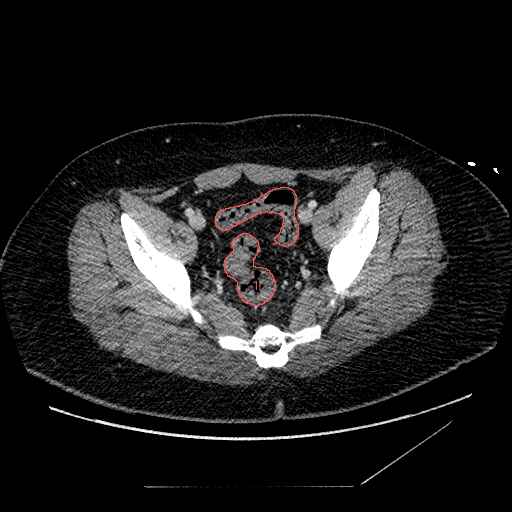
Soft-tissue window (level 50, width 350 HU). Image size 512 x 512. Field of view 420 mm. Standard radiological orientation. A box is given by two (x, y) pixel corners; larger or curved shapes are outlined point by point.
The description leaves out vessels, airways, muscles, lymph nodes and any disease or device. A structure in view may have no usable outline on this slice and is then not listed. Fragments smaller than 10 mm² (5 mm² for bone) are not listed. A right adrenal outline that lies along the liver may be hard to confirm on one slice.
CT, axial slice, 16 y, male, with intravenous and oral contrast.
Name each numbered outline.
1: large bowel
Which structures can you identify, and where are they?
Large bowel: outline (280, 187) (288, 187) (296, 195) (294, 216) (298, 224) (298, 235) (291, 245) (284, 246) (276, 243) (274, 240) (283, 222) (282, 216) (278, 213) (261, 212) (226, 230) (221, 230) (216, 226) (215, 216) (218, 211) (245, 204) (272, 189); outline (242, 233) (247, 233) (258, 241) (259, 251) (253, 260) (253, 265) (269, 270) (275, 281) (273, 294) (262, 304) (254, 305) (244, 302) (238, 293) (237, 282) (227, 275) (224, 270) (224, 260) (233, 250) (231, 243) (234, 238); area 30.7 cm². Bone at outline (124, 214) (137, 224) (158, 251) (178, 260) (185, 268) (189, 279) (189, 304) (184, 309) (160, 292) (135, 264) (122, 229) (121, 218); (193, 312)-(199, 321); outline (262, 326) (273, 326) (288, 334) (294, 334) (306, 328) (317, 326) (319, 328) (319, 335) (309, 341) (297, 343) (288, 352) (287, 360) (282, 365) (268, 367) (261, 366) (257, 362) (255, 356) (248, 351) (244, 349) (229, 349) (223, 347) (220, 343) (220, 339) (225, 336) (233, 336) (249, 341) with a hole (267, 345) (277, 345) (279, 349) (274, 353) (267, 354) (262, 349); outline (372, 190) (377, 191) (379, 195) (377, 237) (356, 277) (346, 288) (341, 290) (335, 286) (328, 272) (330, 253) (334, 245) (352, 228) (354, 219). The body surface (skin) is at outline (285, 113) (340, 116) (399, 132) (467, 168) (499, 199) (510, 220) (510, 290) (491, 349) (447, 375) (388, 401) (333, 417) (264, 425) (201, 425) (134, 415) (79, 397) (32, 374) (20, 354) (2, 296) (0, 255) (22, 217) (56, 174) (86, 150) (133, 130) (160, 124) (228, 122).